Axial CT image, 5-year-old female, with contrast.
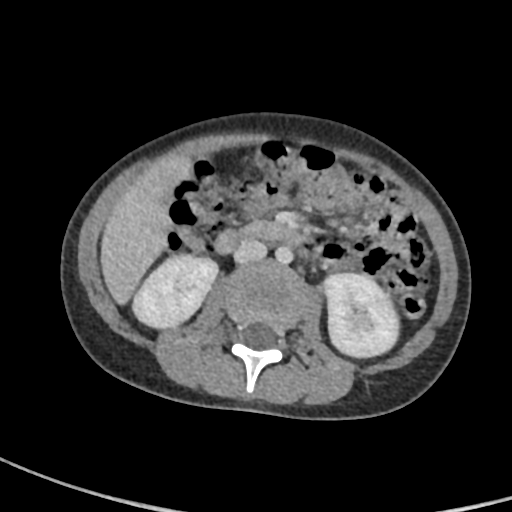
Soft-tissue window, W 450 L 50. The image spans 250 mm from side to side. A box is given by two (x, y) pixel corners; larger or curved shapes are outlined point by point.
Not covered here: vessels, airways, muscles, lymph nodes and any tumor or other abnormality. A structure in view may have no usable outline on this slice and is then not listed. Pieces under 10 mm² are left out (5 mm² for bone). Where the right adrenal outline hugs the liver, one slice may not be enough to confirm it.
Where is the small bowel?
Outline (338, 164) (346, 170) (376, 174) (390, 188) (406, 196) (417, 218) (417, 231) (430, 252) (430, 280) (424, 293) (410, 287) (393, 294) (377, 279) (354, 270) (336, 268) (300, 252) (304, 236) (323, 234) (343, 240) (348, 230) (360, 230) (370, 223) (368, 213) (323, 211) (309, 203) (275, 207) (255, 219) (244, 219) (238, 212) (235, 193) (245, 178) (259, 178) (281, 185) (307, 182) (317, 173); area 29.6 cm².
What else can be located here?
- Vertebral canal: outline (254, 323) (264, 324) (273, 332) (275, 336) (275, 342) (272, 345) (265, 348) (256, 348) (249, 345) (246, 342) (243, 337) (243, 331) (247, 326)
- Liver: outline (178, 155) (189, 157) (190, 163) (169, 192) (161, 251) (130, 296) (120, 304) (108, 290) (102, 271) (101, 248) (106, 222) (119, 199) (148, 168) (160, 160); area 16.1 cm²
- Pancreas: (241, 220)-(267, 234)
- Duodenum: outline (227, 229) (240, 230) (243, 232) (243, 236) (237, 246) (230, 253) (222, 254) (217, 251) (214, 246) (214, 242) (218, 235) (222, 231); outline (270, 223) (278, 223) (294, 231) (300, 237) (300, 242) (296, 245) (292, 245) (282, 241) (258, 237) (255, 233) (256, 230); area 2.9 cm²
- Large bowel: outline (200, 159) (209, 160) (217, 168) (217, 181) (232, 205) (229, 222) (215, 236) (211, 254) (168, 255) (165, 244) (170, 196) (174, 186) (187, 174) (192, 164); outline (266, 140) (316, 144) (335, 151) (339, 155) (339, 159) (332, 167) (319, 170) (306, 180) (293, 180) (287, 183) (273, 181) (265, 176) (263, 170) (254, 160) (257, 146); outline (411, 289) (418, 290) (424, 297) (426, 303) (424, 312) (418, 318) (415, 319) (410, 319) (406, 316) (399, 302) (400, 297) (406, 291); area 19.1 cm²
- Right kidney: outline (175, 256) (208, 258) (217, 265) (217, 274) (199, 307) (185, 320) (164, 328) (144, 323) (134, 313) (132, 306) (134, 296) (142, 283) (160, 264); area 10.3 cm²
- Left kidney: outline (338, 273) (357, 274) (367, 278) (390, 300) (397, 314) (399, 334) (386, 351) (357, 358) (345, 354) (332, 342) (324, 283) (329, 276); area 11.9 cm²
- Bone: outline (237, 343) (254, 351) (277, 349) (282, 355) (278, 361) (267, 363) (261, 368) (255, 379) (253, 389) (250, 392) (246, 388) (248, 380) (245, 362) (241, 357) (232, 352) (232, 347) (234, 344)
- Body surface (skin): outline (247, 111) (307, 114) (362, 130) (411, 162) (435, 187) (452, 212) (465, 242) (470, 266) (471, 293) (465, 327) (439, 377) (425, 392) (403, 407) (373, 417) (320, 420) (189, 405) (154, 395) (111, 375) (89, 356) (76, 337) (62, 297) (60, 257) (70, 218) (89, 187) (118, 159) (149, 140) (193, 122)